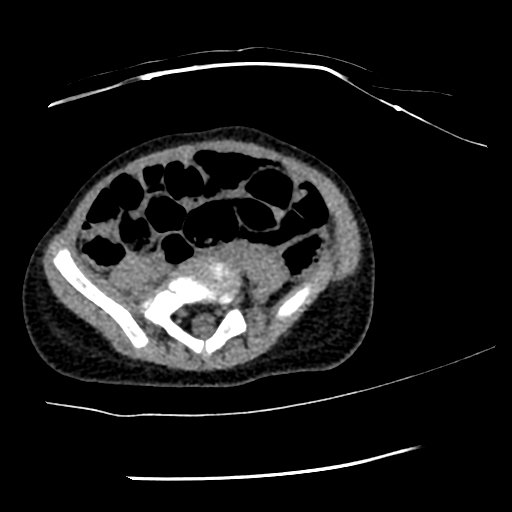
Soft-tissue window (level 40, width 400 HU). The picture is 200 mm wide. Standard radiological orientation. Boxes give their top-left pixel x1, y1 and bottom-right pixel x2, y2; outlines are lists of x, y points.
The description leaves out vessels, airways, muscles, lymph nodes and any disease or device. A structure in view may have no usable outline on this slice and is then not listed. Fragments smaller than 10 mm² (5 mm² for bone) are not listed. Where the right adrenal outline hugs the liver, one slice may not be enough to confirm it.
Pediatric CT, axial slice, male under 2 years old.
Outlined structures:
- Small intestine: outline [201, 148, 235, 150, 284, 162, 320, 190, 329, 209, 328, 222, 275, 248, 252, 245, 229, 256, 201, 254, 179, 265, 169, 265, 149, 255, 129, 255, 108, 270, 89, 266, 78, 250, 77, 237, 83, 216, 103, 185, 123, 170, 185, 157]; 33.0 cm²
- Large intestine: outline [323, 229, 327, 232, 326, 242, 318, 264, 312, 272, 303, 279, 298, 281, 290, 279, 288, 277, 286, 267, 277, 251, 280, 248, 312, 232]; 2.4 cm²
- Bones: outline [64, 249, 69, 252, 70, 257, 77, 268, 94, 286, 129, 312, 147, 338, 145, 345, 136, 347, 121, 326, 107, 312, 75, 288, 62, 275, 54, 263, 54, 258, 59, 251]; outline [181, 277, 190, 278, 213, 292, 212, 298, 205, 297, 183, 303, 169, 315, 170, 320, 184, 332, 205, 342, 215, 333, 226, 315, 235, 309, 241, 314, 245, 329, 228, 338, 221, 346, 209, 353, 204, 346, 201, 351, 196, 352, 170, 335, 161, 325, 149, 319, 145, 315, 147, 308, 144, 304, 151, 302, 160, 292, 168, 290, 170, 283]; x1=278 y1=287 x2=308 y2=315
- Skin surface: outline [226, 126, 260, 130, 312, 154, 336, 172, 357, 199, 371, 236, 375, 262, 371, 317, 357, 348, 346, 359, 327, 369, 277, 375, 231, 387, 108, 385, 76, 379, 53, 369, 34, 348, 22, 307, 26, 270, 42, 237, 94, 176, 121, 154, 162, 136]